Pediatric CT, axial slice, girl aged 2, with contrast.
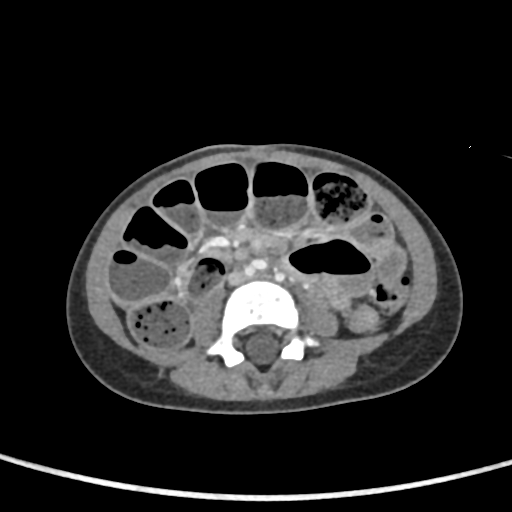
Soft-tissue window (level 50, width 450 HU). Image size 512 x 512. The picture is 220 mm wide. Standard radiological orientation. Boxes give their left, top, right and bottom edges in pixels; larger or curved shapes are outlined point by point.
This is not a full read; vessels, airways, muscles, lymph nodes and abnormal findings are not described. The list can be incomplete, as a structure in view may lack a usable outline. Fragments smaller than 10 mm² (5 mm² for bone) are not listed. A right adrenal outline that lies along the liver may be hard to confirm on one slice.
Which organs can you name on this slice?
Large bowel, small bowel and duodenum.
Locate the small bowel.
Outline (247, 227) (285, 238) (289, 242) (287, 250) (280, 255) (255, 257) (242, 265) (232, 268) (229, 267) (222, 258) (205, 252) (211, 246) (237, 248) (240, 245) (240, 242) (238, 240) (229, 239) (227, 234) (231, 231) (238, 231); outline (331, 239) (345, 240) (371, 256) (380, 255) (399, 244) (406, 252) (405, 265) (390, 284) (375, 281) (361, 297) (325, 291) (310, 281) (297, 282) (284, 270) (284, 260) (290, 252) (307, 244); left=370, top=211, right=387, bottom=223; area 12.7 cm².
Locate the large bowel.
Outline (256, 159) (298, 167) (309, 179) (327, 170) (353, 178) (369, 196) (369, 221) (372, 224) (386, 221) (391, 224) (392, 244) (379, 253) (368, 253) (346, 235) (345, 228) (329, 225) (313, 213) (309, 213) (300, 226) (290, 232) (272, 232) (245, 222) (226, 227) (204, 224) (193, 236) (183, 261) (171, 278) (173, 295) (191, 312) (189, 340) (182, 347) (170, 351) (140, 345) (128, 329) (127, 311) (112, 299) (105, 278) (106, 266) (126, 221) (151, 193) (176, 176) (213, 164); outline (202, 255) (213, 256) (220, 259) (227, 268) (227, 274) (223, 281) (202, 301) (196, 302) (188, 297) (185, 290) (185, 284) (192, 265); outline (361, 304) (365, 304) (373, 308) (377, 312) (379, 319) (377, 326) (374, 329) (366, 332) (357, 333) (352, 331) (348, 326) (351, 315) (356, 308); outline (408, 271) (411, 272) (411, 287) (407, 300) (402, 306) (394, 312) (390, 314) (385, 313) (372, 300) (376, 295) (374, 285) (378, 282) (384, 286) (390, 286); area 46.7 cm².
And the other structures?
- Duodenum: left=329, top=295, right=351, bottom=310
- Bone: outline (250, 282) (270, 282) (284, 289) (290, 295) (297, 311) (297, 324) (294, 328) (287, 328) (274, 323) (253, 323) (238, 330) (231, 338) (231, 345) (242, 354) (243, 360) (238, 364) (228, 366) (219, 353) (208, 353) (208, 350) (222, 335) (224, 313) (231, 295) (236, 289); left=281, top=338, right=316, bottom=360
- Body surface (skin): outline (238, 145) (302, 145) (342, 154) (384, 174) (425, 212) (452, 254) (462, 290) (462, 314) (457, 335) (445, 357) (431, 372) (399, 391) (372, 399) (303, 411) (234, 415) (139, 403) (114, 392) (88, 370) (70, 337) (66, 300) (75, 260) (91, 228) (110, 203) (146, 173) (199, 149)